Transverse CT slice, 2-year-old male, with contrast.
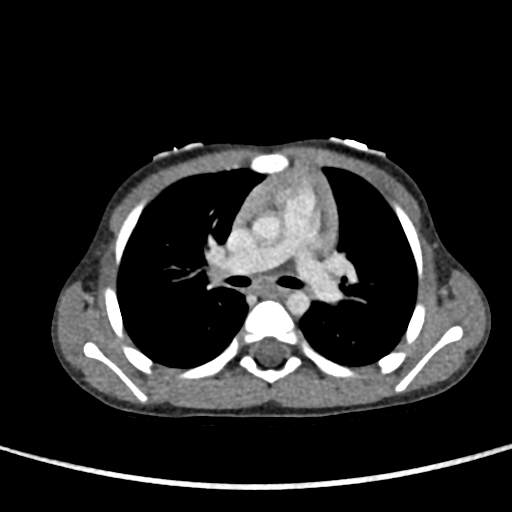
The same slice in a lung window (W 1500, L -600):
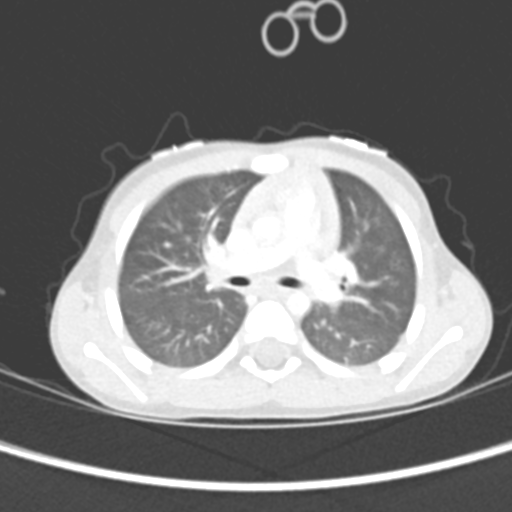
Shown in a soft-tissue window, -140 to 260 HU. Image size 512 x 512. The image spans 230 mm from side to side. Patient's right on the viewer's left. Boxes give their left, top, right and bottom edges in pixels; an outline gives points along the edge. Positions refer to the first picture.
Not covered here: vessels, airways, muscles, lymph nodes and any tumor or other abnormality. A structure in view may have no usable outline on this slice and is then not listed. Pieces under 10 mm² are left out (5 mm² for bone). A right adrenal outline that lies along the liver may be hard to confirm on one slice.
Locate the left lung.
Outline (331, 168) (357, 176) (380, 195) (397, 219) (415, 265) (415, 300) (405, 330) (388, 352) (369, 363) (342, 363) (327, 357) (310, 343) (300, 326) (315, 304) (324, 304) (334, 310) (343, 302) (367, 303) (350, 293) (353, 286) (362, 282) (348, 256) (349, 251) (340, 248) (340, 212) (326, 172).
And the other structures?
- Spinal canal: left=257, top=338, right=283, bottom=365
- Right lung: outline (235, 170) (252, 172) (253, 186) (233, 217) (224, 241) (219, 242) (214, 236) (215, 219) (202, 244) (203, 262) (193, 269) (187, 268) (188, 273) (180, 279) (203, 273) (208, 292) (222, 288) (236, 291) (247, 307) (245, 316) (231, 340) (211, 359) (189, 367) (161, 363) (135, 343) (124, 324) (118, 299) (118, 277) (126, 246) (143, 213) (166, 190) (188, 178); left=229, top=276, right=248, bottom=285
- Thymus: outline (296, 167) (315, 168) (322, 173) (327, 182) (336, 212) (335, 240) (329, 248) (326, 247) (326, 211) (322, 196) (314, 186) (299, 187) (288, 184) (276, 192) (247, 221) (237, 227) (233, 226) (249, 194) (255, 187) (279, 172)
- Esophagus: left=255, top=286, right=284, bottom=295
- Skeleton: outline (88, 342) (95, 345) (101, 353) (123, 373) (146, 397) (145, 400) (143, 401) (138, 398) (126, 383) (107, 364) (99, 359) (88, 357) (84, 353) (83, 348); left=105, top=289, right=121, bottom=336; outline (140, 205) (141, 209) (139, 214) (127, 237) (118, 260) (116, 258) (116, 243) (118, 236) (128, 216) (135, 208); left=124, top=347, right=151, bottom=373; outline (235, 339) (237, 342) (235, 353) (219, 370) (209, 375) (201, 377) (190, 378) (183, 376) (183, 374) (186, 372) (207, 364) (217, 358) (231, 345); outline (246, 356) (250, 357) (254, 362) (255, 367) (263, 372) (268, 370) (282, 370) (285, 367) (288, 360) (292, 357) (297, 358) (300, 361) (300, 363) (293, 370) (270, 382) (254, 374) (240, 363) (242, 359); left=245, top=300, right=296, bottom=343; left=252, top=154, right=287, bottom=172; outline (304, 345) (322, 358) (347, 369) (351, 372) (351, 375) (335, 376) (326, 372) (306, 354) (304, 351); left=379, top=352, right=405, bottom=373; outline (397, 207) (407, 216) (415, 230) (421, 252) (422, 263) (420, 273) (410, 242) (398, 216) (396, 210); outline (455, 326) (461, 328) (461, 337) (457, 340) (451, 341) (443, 345) (434, 352) (407, 385) (402, 390) (396, 390) (396, 387) (400, 382) (441, 339) (444, 334) (450, 328); left=407, top=305, right=424, bottom=342
- Outer skin contour: outline (314, 138) (342, 138) (371, 147) (397, 164) (418, 187) (441, 240) (479, 285) (489, 308) (486, 342) (467, 373) (441, 393) (416, 402) (311, 418) (143, 417) (111, 407) (77, 384) (62, 366) (54, 349) (52, 317) (66, 280) (88, 247) (110, 198) (122, 182) (158, 154) (179, 146) (195, 143) (274, 144)